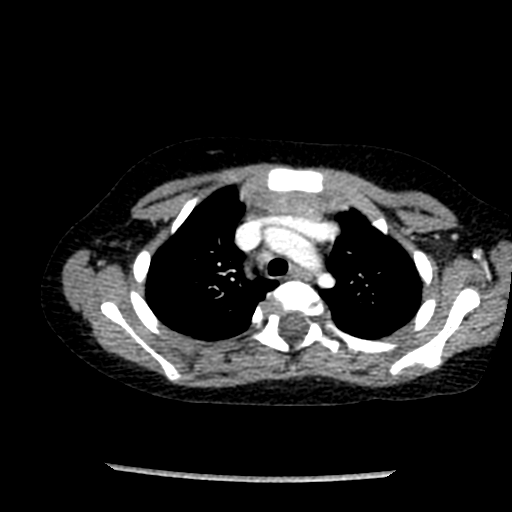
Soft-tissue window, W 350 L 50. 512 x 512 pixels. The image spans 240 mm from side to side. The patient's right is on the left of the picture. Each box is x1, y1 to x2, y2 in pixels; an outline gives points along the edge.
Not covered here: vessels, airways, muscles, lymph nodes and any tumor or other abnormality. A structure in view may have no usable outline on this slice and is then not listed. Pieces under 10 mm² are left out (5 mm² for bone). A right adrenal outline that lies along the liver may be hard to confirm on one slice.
CT, axial slice, 4 y, boy, IV and oral contrast given.
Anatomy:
Spinal canal at outline [291, 314, 302, 315, 307, 321, 307, 330, 300, 341, 289, 341, 284, 337, 281, 323, 287, 316]. The right lung is at outline [228, 188, 233, 190, 242, 208, 231, 238, 241, 255, 236, 264, 230, 258, 226, 265, 221, 259, 217, 260, 215, 265, 218, 269, 213, 274, 227, 277, 239, 288, 244, 287, 244, 282, 254, 286, 259, 280, 273, 282, 274, 285, 255, 303, 244, 329, 226, 337, 208, 339, 179, 331, 154, 312, 148, 298, 148, 276, 155, 256, 190, 215, 215, 194] with a hole [209, 283, 216, 283, 226, 295, 212, 300, 217, 293, 205, 288]. Left lung: outline [350, 210, 357, 211, 407, 254, 420, 282, 419, 303, 413, 315, 393, 331, 375, 338, 360, 337, 340, 328, 321, 294, 336, 283, 329, 268, 329, 259, 342, 233, 338, 218]. Thymus: outline [303, 192, 311, 194, 322, 201, 323, 215, 320, 219, 315, 219, 302, 213, 293, 211, 283, 211, 275, 215, 271, 215, 269, 213, 268, 210, 270, 206, 274, 203]. The esophagus is at x1=287 y1=267 x2=311 y2=281. Bones at outline [105, 302, 111, 302, 116, 306, 122, 318, 133, 332, 149, 348, 168, 362, 176, 371, 178, 377, 171, 379, 166, 374, 165, 370, 159, 361, 150, 352, 143, 347, 125, 328, 102, 312, 101, 306]; outline [132, 292, 135, 292, 145, 302, 155, 317, 155, 327, 157, 330, 156, 333, 150, 330, 136, 313, 131, 301]; x1=133 y1=251 x2=149 y2=281; outline [193, 199, 195, 199, 196, 201, 192, 209, 175, 230, 172, 231, 173, 223, 182, 208, 188, 201]; x1=253 y1=307 x2=262 y2=322; outline [271, 315, 276, 315, 278, 317, 277, 334, 287, 345, 286, 350, 281, 350, 269, 346, 262, 343, 255, 337, 262, 332, 266, 327, 269, 321, 269, 317]; outline [280, 168, 295, 171, 317, 172, 322, 177, 322, 188, 316, 192, 295, 189, 285, 191, 271, 189, 268, 186, 268, 175, 272, 170]; outline [292, 281, 299, 281, 306, 284, 313, 290, 319, 298, 316, 301, 313, 301, 309, 305, 309, 307, 315, 307, 320, 303, 322, 306, 322, 310, 320, 313, 312, 315, 306, 314, 298, 309, 284, 308, 283, 304, 273, 293, 281, 285]; x1=302 y1=323 x2=338 y2=352; outline [328, 323, 331, 323, 343, 334, 348, 336, 370, 342, 390, 344, 393, 346, 387, 350, 377, 352, 355, 350, 351, 348, 341, 336, 335, 335, 331, 330, 328, 329, 326, 327]; x1=374 y1=218 x2=387 y2=232; outline [465, 289, 473, 290, 479, 298, 479, 303, 464, 314, 457, 328, 445, 340, 439, 356, 439, 363, 432, 367, 428, 367, 422, 363, 414, 362, 403, 367, 396, 373, 392, 373, 390, 371, 391, 367, 397, 361, 429, 342, 443, 329, 453, 303, 459, 294]; x1=414 y1=252 x2=431 y2=283; x1=415 y1=300 x2=435 y2=330. Skin surface at outline [206, 136, 359, 143, 391, 148, 436, 166, 510, 217, 510, 303, 477, 380, 462, 392, 415, 401, 371, 401, 327, 407, 208, 405, 173, 401, 138, 391, 97, 371, 75, 355, 50, 327, 41, 304, 42, 277, 54, 248, 63, 235, 138, 161, 170, 144].